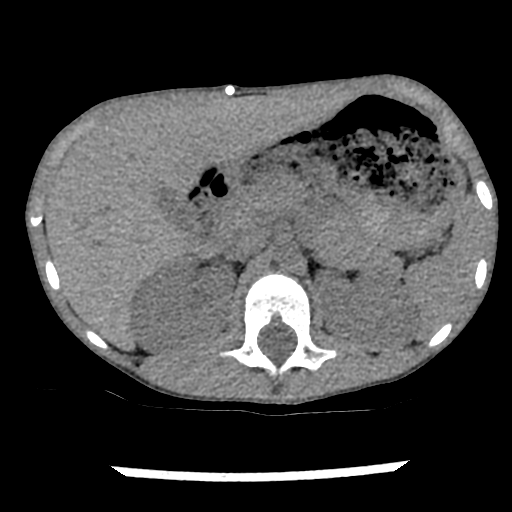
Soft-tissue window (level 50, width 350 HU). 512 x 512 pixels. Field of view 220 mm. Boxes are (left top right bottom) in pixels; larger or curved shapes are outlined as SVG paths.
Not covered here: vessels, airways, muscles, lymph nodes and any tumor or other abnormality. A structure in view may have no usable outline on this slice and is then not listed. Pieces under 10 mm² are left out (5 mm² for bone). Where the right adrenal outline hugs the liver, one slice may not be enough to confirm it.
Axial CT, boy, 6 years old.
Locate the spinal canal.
At (256 323 296 361).
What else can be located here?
Liver: outline M333 91H355L356 94L333 111L292 133L210 162L189 191L167 182L155 185L152 196L161 216L175 229L212 242L215 251L208 257H200L195 252L182 254L151 271L139 282L128 309L134 344L131 349L114 344L77 313L66 294L50 248L46 203L61 164L83 138L112 116L131 108Z
Gallbladder: (154 184 195 231)
Spleen: outline M470 192L477 202L485 233V248L475 266L471 292L462 308L429 339L417 341L420 311L404 279V272L410 265L442 250L450 238L458 211Z
Stomach: outline M363 93L397 98L432 117L439 126L448 152L465 170V193L445 234L433 245L394 249L370 241L358 231L345 208L309 207L304 182L284 165H270L236 189L232 187L225 170L227 160L298 132Z
Pancreas: outline M273 166L288 169L302 183L304 196L297 212L276 217L268 225L246 233L239 237L228 251L221 254L213 235L219 226L222 205L236 191Z; outline M336 209H343L347 212L355 230L361 237L372 244L391 250L398 256L402 263L401 274L398 278L384 269L336 267L326 265L317 258L311 243L312 229L321 218Z
Duodenum: outline M219 172H222L226 175L230 185V191L227 197L219 205L217 224L215 228L209 234H205L198 225L197 218L208 199V186L216 174Z
Small intestine: outline M304 205L309 210L326 211L313 223L309 231L308 239L311 251L307 252L298 240L290 241L283 244H271L270 238L274 221L279 218L297 215Z
Large intestine: outline M213 163L217 164L219 167L206 186L207 196L203 205L199 211L196 212L194 205L182 193H189L205 169Z
Right kidney: outline M214 262L227 264L234 273L231 308L224 330L215 338L186 349L166 353L144 349L135 337L131 320L132 303L141 283L151 274L171 266L193 263L202 268Z
Left kidney: outline M321 268L338 271L348 282L367 271H382L396 278L406 288L417 309V326L410 341L401 349H387L329 332L314 284V273Z
Skeleton: (33 218 39 224); (46 264 59 287); (89 333 103 346); outline M272 274L291 279L303 290L309 308V337L317 348L333 352L331 357L314 369L299 365L283 368L294 352L298 340L294 329L283 320L278 311L270 314L269 320L259 330L256 338L260 351L273 365L272 370L247 365L231 354L244 343L246 298L250 289L261 278Z; (431 325 450 344); (476 261 485 285); (477 183 491 206)
Outer skin contour: outline M380 74L418 82L453 111L469 133L485 165L497 200V249L487 290L467 324L432 359L400 379L301 405L208 403L172 397L139 383L99 357L64 324L38 276L26 229V204L43 154L75 118L106 100L140 92L224 84L264 87Z